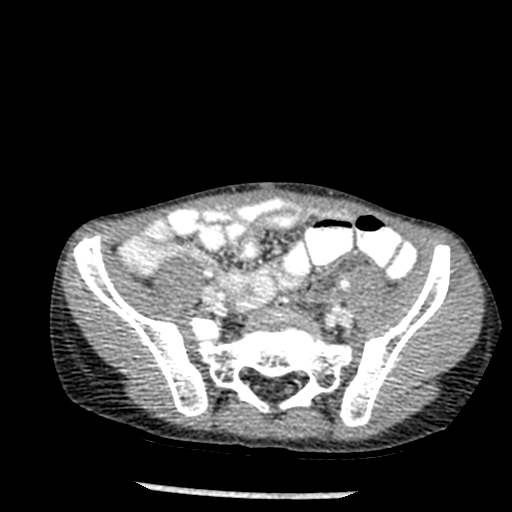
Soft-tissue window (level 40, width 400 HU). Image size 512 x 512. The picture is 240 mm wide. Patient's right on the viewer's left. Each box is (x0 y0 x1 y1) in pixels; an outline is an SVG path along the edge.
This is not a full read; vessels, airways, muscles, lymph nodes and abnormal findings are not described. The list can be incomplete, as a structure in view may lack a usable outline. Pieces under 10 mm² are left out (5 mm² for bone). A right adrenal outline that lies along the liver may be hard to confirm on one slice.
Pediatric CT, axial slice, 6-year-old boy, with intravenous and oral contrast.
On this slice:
| Structure | Location |
|---|---|
| Small intestine | outline M267 197H281L325 208L345 207L355 213L345 216L313 213L290 229L264 232L259 236V255L252 260L240 259L230 246L210 251L209 254L230 273L247 272L278 257L286 273L305 277L295 288L282 290L254 309L242 313L231 311L215 272L197 257L181 253L171 255L147 279L129 272L116 259L115 249L122 241L150 220L171 210L180 207L226 210Z |
| Large intestine | outline M361 213L374 214L384 220L419 252L418 260L404 276L389 281L382 267L369 255L371 263L346 275L328 305L322 309L306 305L300 299L299 290L310 276L351 254H368L362 249L352 248L326 263L315 265L305 274H297L282 265L287 246L316 218H352Z |
| Skeleton | outline M97 235L100 237L99 250L104 268L120 297L144 317L176 326L187 358L204 383L207 406L201 413L188 416L178 410L167 380L148 346L127 321L90 289L81 276L73 255L74 249L84 238Z; outline M196 317L211 320L218 327L217 337L210 340L215 346L236 342L257 331L280 332L292 328L326 345L348 346L351 359L340 367L339 383L332 390L316 394L306 406L284 409L280 405L300 391L310 376L301 369L270 376L253 367L243 366L237 376L268 407L267 411H262L240 399L234 389L216 384L210 374V364L204 361L198 350L202 341L190 323Z; outline M437 245L448 246L450 254L449 282L443 301L399 351L398 358L379 387L367 421L361 425L349 426L340 415L341 406L346 388L358 372L365 343L382 336L407 315L426 282Z |
| Outer skin contour | outline M247 182H298L340 190L375 206L437 223L465 242L493 294L499 327L479 379L455 415L442 428L415 441L378 451L298 453L158 437L96 415L66 394L51 353L49 305L56 264L70 235L98 216Z |